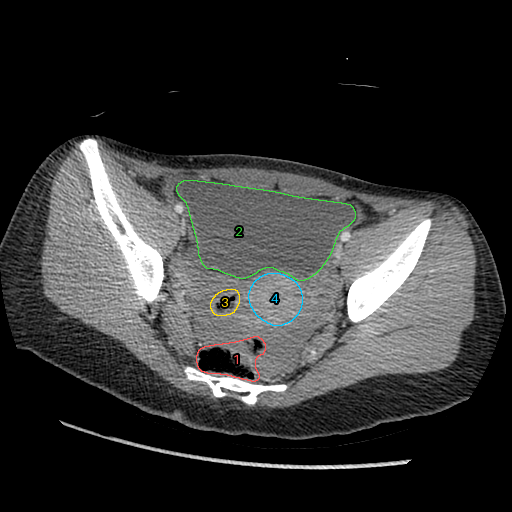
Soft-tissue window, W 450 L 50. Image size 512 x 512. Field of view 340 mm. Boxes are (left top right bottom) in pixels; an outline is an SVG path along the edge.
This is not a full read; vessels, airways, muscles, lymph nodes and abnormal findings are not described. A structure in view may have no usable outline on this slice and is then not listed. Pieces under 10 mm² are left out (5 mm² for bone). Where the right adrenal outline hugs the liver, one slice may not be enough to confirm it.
Pediatric CT, axial slice, 16-year-old girl, with intravenous contrast.
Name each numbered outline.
1: rectum
2: urinary bladder
3: small intestine
4: uterus and cervix
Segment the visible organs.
| Label | Position |
|---|---|
| Small intestine | (210 289 239 315); 2.9 cm² |
| Urinary bladder | outline M183 180L346 203L353 207L355 218L339 232L329 257L309 278L297 280L272 267L239 278L202 264L188 208L176 191V186Z; 54.6 cm² |
| Rectum | (196 336 265 381); 9.7 cm² |
| Uterus and cervix | (248 273 302 325); 10.0 cm² |
| Bones | outline M88 139L94 140L97 144L108 181L126 219L137 235L162 258V282L158 296L151 301L138 292L120 245L105 226L96 207L89 168L80 148V145Z; outline M188 367L193 368L203 374L217 378L230 377L251 384L263 386L283 384L286 386V388L283 391H261L256 395L255 402L249 404L242 399L243 396H247L250 393L249 391H236L221 386L220 390L225 394L219 397L215 396L207 382L201 380L188 379L185 371Z; outline M426 219L430 221V227L422 251L414 268L403 283L380 308L367 317L356 322L350 319L347 310V296L353 282L383 262Z |
| Skin surface | outline M87 134L104 136L160 154H245L290 160L376 184L438 192L456 199L481 230L503 292L504 309L499 332L475 386L461 402L445 411L385 423L348 435L301 440L235 436L191 429L145 413L27 351L14 337L1 296V235L24 189L47 156L64 142Z |